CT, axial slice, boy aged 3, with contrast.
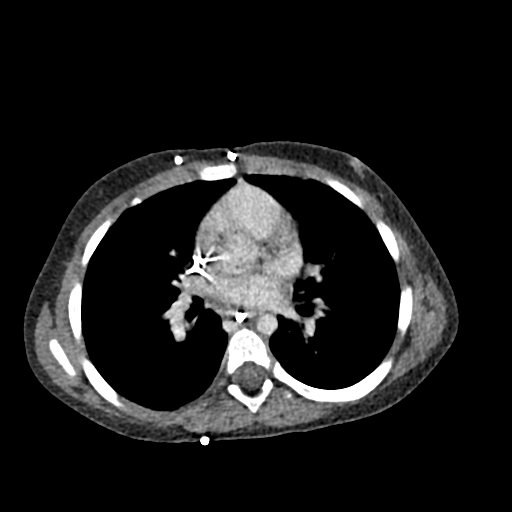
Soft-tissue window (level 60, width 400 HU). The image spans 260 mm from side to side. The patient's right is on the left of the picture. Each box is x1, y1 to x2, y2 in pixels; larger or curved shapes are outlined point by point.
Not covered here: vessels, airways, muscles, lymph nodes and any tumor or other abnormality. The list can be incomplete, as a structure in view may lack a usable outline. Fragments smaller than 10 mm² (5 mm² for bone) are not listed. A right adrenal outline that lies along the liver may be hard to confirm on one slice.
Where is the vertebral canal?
At x1=236 y1=362 x2=264 y2=390.
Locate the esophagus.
At x1=226 y1=305 x2=256 y2=328.
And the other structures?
Right lung: outline [225, 179, 231, 179, 232, 184, 201, 218, 193, 237, 191, 261, 171, 281, 178, 293, 163, 314, 174, 339, 180, 342, 193, 325, 186, 318, 186, 313, 194, 299, 200, 300, 204, 308, 218, 316, 227, 336, 225, 350, 211, 383, 199, 396, 175, 409, 152, 409, 117, 392, 90, 359, 82, 333, 82, 289, 86, 270, 101, 240, 128, 208, 174, 186, 198, 180]
Left lung: outline [253, 175, 287, 176, 303, 182, 314, 180, 327, 186, 366, 216, 393, 262, 399, 287, 393, 338, 381, 360, 350, 385, 333, 389, 309, 385, 289, 373, 270, 348, 270, 339, 278, 330, 281, 318, 293, 322, 307, 344, 331, 309, 321, 295, 310, 299, 297, 297, 305, 292, 297, 288, 300, 283, 310, 281, 311, 287, 324, 279, 322, 270, 326, 265, 307, 260, 304, 256, 303, 217, 296, 216, 274, 194, 253, 183]
Heart: outline [241, 181, 260, 188, 286, 210, 295, 224, 300, 242, 301, 263, 293, 284, 284, 298, 265, 312, 210, 299, 196, 288, 192, 279, 198, 226, 229, 189]
Bone: x1=50 y1=339 x2=75 y2=375; x1=68 y1=284 x2=81 y2=338; outline [108, 220, 109, 225, 107, 229, 87, 261, 84, 264, 82, 263, 84, 251, 90, 238, 95, 231]; outline [84, 360, 88, 361, 94, 367, 100, 376, 113, 390, 116, 395, 116, 399, 120, 405, 116, 405, 106, 399, 93, 386, 84, 370, 82, 363]; x1=201 y1=165 x2=235 y2=179; x1=228 y1=328 x2=269 y2=373; outline [267, 379, 271, 382, 272, 386, 255, 411, 252, 411, 245, 403, 234, 396, 228, 389, 228, 387, 233, 384, 239, 388, 243, 395, 249, 398, 256, 398, 263, 392, 262, 386]; outline [388, 361, 390, 362, 388, 371, 371, 390, 357, 399, 347, 401, 318, 401, 307, 398, 276, 377, 273, 370, 275, 364, 278, 363, 288, 375, 302, 384, 322, 390, 340, 390, 358, 383, 384, 362]; outline [329, 180, 336, 181, 345, 186, 359, 198, 361, 204, 359, 205, 355, 203, 335, 189, 328, 183]; x1=378 y1=222 x2=398 y2=259; x1=398 y1=288 x2=412 y2=331
Body surface (skin): outline [265, 141, 303, 142, 345, 152, 372, 169, 406, 207, 438, 258, 457, 306, 455, 336, 431, 372, 397, 403, 361, 419, 270, 437, 210, 442, 157, 442, 128, 437, 88, 419, 51, 394, 37, 379, 28, 362, 24, 316, 30, 293, 54, 241, 83, 193, 107, 173, 148, 154]